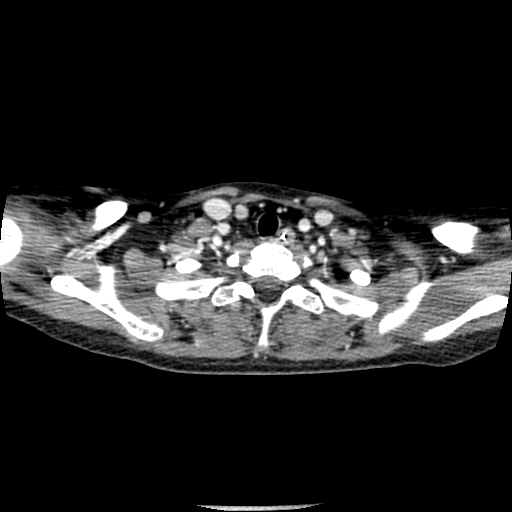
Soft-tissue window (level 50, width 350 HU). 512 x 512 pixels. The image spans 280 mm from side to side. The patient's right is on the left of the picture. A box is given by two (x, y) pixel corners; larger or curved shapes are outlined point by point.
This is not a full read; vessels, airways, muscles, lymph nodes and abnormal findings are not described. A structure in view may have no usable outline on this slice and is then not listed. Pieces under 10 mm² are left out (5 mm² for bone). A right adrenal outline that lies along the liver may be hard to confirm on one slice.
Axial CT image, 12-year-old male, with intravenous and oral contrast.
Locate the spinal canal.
At (256, 277)-(280, 300).
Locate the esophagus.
At (278, 232)-(287, 241).
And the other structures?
- Bones: (0, 218)-(21, 264); outline (108, 267) (113, 270) (112, 288) (118, 303) (127, 312) (141, 321) (161, 329) (162, 333) (159, 337) (152, 340) (136, 337) (115, 318) (98, 309) (88, 301) (60, 293) (51, 285) (51, 281) (55, 276) (68, 275) (90, 291) (98, 294) (103, 286) (100, 270); (93, 201)-(126, 229); (156, 278)-(223, 300); (176, 258)-(199, 273); (212, 282)-(253, 305); (228, 251)-(239, 266); (243, 243)-(299, 280); outline (295, 285) (299, 285) (317, 296) (323, 307) (322, 311) (316, 313) (314, 311) (304, 309) (301, 306) (297, 305) (294, 303) (294, 300) (292, 298) (286, 299) (279, 307) (272, 312) (269, 317) (266, 330) (267, 344) (260, 344) (259, 341) (265, 322) (263, 310) (265, 308) (277, 306) (280, 302) (281, 295) (288, 288); outline (312, 280) (317, 280) (326, 287) (331, 289) (339, 290) (374, 302) (376, 304) (376, 309) (370, 316) (361, 316) (354, 313) (341, 313) (332, 307) (326, 305) (322, 298) (320, 290) (310, 283); (350, 269)-(370, 286); outline (422, 282) (427, 282) (430, 285) (422, 293) (415, 307) (399, 323) (381, 333) (379, 331) (380, 322) (386, 316) (402, 309) (410, 301) (409, 294) (415, 287); outline (490, 294) (504, 296) (506, 298) (506, 303) (504, 307) (494, 312) (469, 319) (456, 327) (446, 336) (439, 339) (430, 340) (425, 338) (425, 334) (428, 331) (458, 318) (472, 306) (483, 300) (487, 297) (487, 295); (433, 222)-(476, 252)
- Skin surface: outline (233, 181) (279, 184) (372, 206) (492, 206) (503, 210) (510, 216) (510, 301) (494, 343) (471, 359) (447, 366) (404, 365) (297, 375) (178, 373) (64, 343) (18, 320) (4, 305) (0, 282) (1, 210) (16, 188) (26, 185) (86, 185) (177, 192)